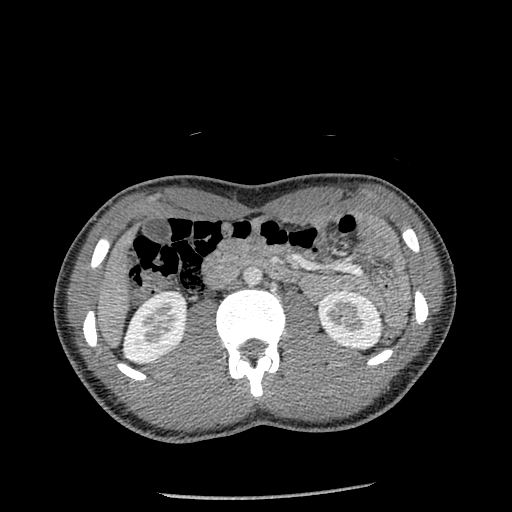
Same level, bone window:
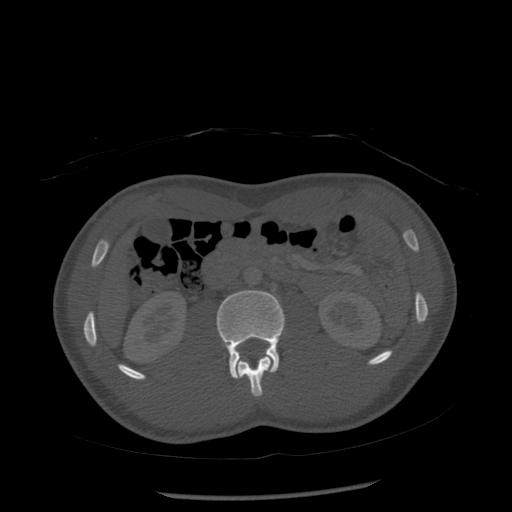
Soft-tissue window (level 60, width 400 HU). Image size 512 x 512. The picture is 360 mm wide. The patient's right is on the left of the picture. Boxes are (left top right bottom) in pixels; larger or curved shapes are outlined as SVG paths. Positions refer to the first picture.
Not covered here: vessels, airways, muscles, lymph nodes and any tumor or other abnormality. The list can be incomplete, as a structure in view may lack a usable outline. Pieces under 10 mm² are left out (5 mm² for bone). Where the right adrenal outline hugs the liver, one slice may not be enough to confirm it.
Transverse CT slice, 15-year-old boy.
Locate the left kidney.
Outline M336 291L360 294L367 298L377 309L381 322V332L378 341L371 347L355 349L344 346L333 340L323 329L318 317L319 303L325 296Z; 14.5 cm².
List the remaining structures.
Spinal canal: (240 339 263 358)
Liver: outline M136 223L138 225L126 250L124 259V273L128 295L127 311L119 342L116 347L112 348L107 344L100 331L97 317L98 299L110 253L122 234Z; 12.8 cm²
Gallbladder: (142 216 171 242); 3.1 cm²
Duodenum: outline M215 251L259 254L270 262L288 269L291 272V276L288 280L281 281L269 276L259 266L249 264L242 265L227 262L216 263L205 272H202L201 263L203 259L207 255Z; 6.0 cm²
Small intestine: outline M307 212H318L328 217L325 230L327 255L323 259L313 261L297 253L271 256L259 251L216 248L199 260L203 289L192 293L184 287L181 256L172 243L173 230L168 217L231 220Z; outline M357 213L384 221L399 240L411 288V305L404 327L388 324L375 302L363 293L336 288L325 293L314 304L294 280L298 271L365 277L371 275L375 267L355 254L359 230Z; 60.1 cm²
Large intestine: outline M138 234L153 243L168 244L176 251L180 260V288L160 289L149 295L138 305L131 307L126 263L132 243Z; (329 213 357 238); outline M384 324L391 328H397L403 331L392 343L389 345L382 346L379 345V343L382 339V327Z; 18.4 cm²
Right kidney: outline M167 290L180 293L186 302L185 326L181 340L176 346L153 361L143 364L133 363L126 358L123 350L124 336L130 320L140 305L149 297Z; 17.1 cm²
Bones: (84 312 97 345); (92 240 109 266); outline M119 364H124L142 373L144 375V378L134 379L126 375L119 369Z; outline M241 290L269 292L277 298L285 316L276 347L278 367L273 372L266 371L263 374L260 382L262 391L257 396L251 393L247 377L235 378L230 374L229 353L216 325V314L221 303L229 295Z with a hole M253 337L268 344L264 355L254 368L240 357L237 350L240 344Z; outline M385 350L391 351L390 356L386 360L374 365L368 362L371 358Z; (403 230 418 250); (415 292 427 321)
Skin surface: outline M319 173L365 174L391 183L426 214L447 249L455 276L453 317L435 357L411 388L381 415L339 431H295L268 424L202 441L167 443L136 433L109 415L74 371L60 343L54 321V290L60 267L72 242L92 215L125 188L163 176L194 175L239 184H263Z